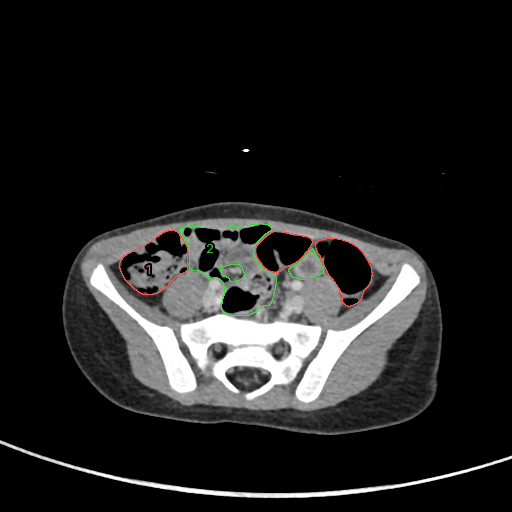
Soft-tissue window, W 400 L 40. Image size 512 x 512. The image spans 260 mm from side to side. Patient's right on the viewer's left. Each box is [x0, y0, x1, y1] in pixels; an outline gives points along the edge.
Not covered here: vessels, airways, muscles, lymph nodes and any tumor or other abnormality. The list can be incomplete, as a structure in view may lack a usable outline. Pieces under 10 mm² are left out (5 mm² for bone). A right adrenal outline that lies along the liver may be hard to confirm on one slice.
Axial CT image, girl aged 4, contrast given.
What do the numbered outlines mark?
1: large intestine
2: small intestine
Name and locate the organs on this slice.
Small intestine: outline 258,223 271,227 255,244 253,253 258,264 276,277 273,298 269,305 264,305 249,315 230,315 221,309 223,283 216,277 208,278 189,268 189,247 179,230 184,226 227,227 with a hole 230,264 238,264 242,268 244,274 240,279 231,281 221,273 220,267; outline 312,248 321,263 323,272 309,279 298,279 292,277 288,269 300,261
Large intestine: outline 172,229 179,233 187,246 187,270 176,276 159,292 142,294 124,279 119,268 119,262 127,253 144,245 162,232; [255, 231, 312, 272]; [315, 238, 372, 306]
Bones: outline 100,264 117,293 134,311 153,324 171,329 179,350 193,374 195,387 192,390 179,392 171,386 161,354 152,337 123,308 92,285 90,279 94,270; outline 218,314 259,324 284,322 318,326 321,330 315,346 299,359 299,368 291,379 275,383 267,391 249,399 246,396 248,394 271,379 272,374 267,369 255,365 230,366 224,375 237,390 232,391 214,374 213,369 236,347 223,341 212,342 206,349 206,362 201,367 182,339 183,325 with a hole 280,337 290,343 292,352 286,359 277,362 262,347; outline 405,264 410,266 418,276 417,284 403,299 363,329 348,344 335,361 320,392 314,399 307,402 299,399 296,395 297,387 308,366 321,349 328,330 346,330 362,321 385,298
Skin surface: outline 217,202 252,202 306,210 397,240 416,251 435,280 442,321 440,365 435,391 428,406 417,416 388,427 340,435 308,435 235,423 190,423 157,418 120,407 100,394 77,366 62,322 64,286 77,254 92,239 110,230